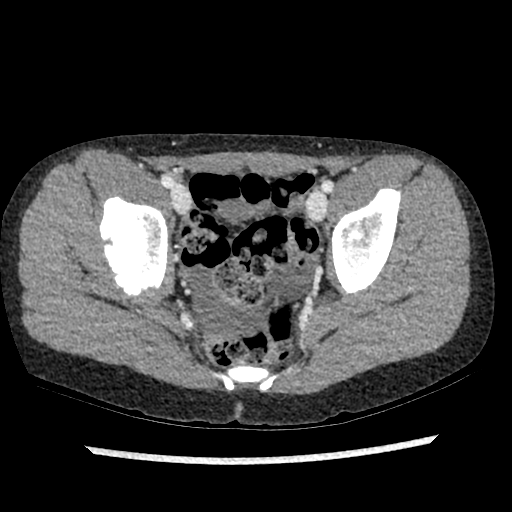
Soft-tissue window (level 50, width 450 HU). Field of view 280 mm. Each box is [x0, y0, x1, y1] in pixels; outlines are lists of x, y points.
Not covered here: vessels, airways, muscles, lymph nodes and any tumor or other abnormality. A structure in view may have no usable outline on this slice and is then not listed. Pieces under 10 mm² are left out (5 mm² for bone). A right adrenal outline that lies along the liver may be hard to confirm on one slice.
Axial CT, 9-year-old male, with intravenous contrast.
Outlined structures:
Small intestine: outline 200,171 219,174 254,172 263,175 268,181 271,207 245,223 229,224 218,213 199,208 193,203 187,182 193,173. The large intestine is at outline 298,172 312,173 316,177 304,211 321,234 317,261 306,276 298,281 276,283 259,305 240,309 218,292 207,269 181,265 177,228 185,212 197,209 214,214 235,234 273,207 272,176 287,178. The rectum is at outline 293,299 301,299 303,302 297,317 297,352 292,364 281,370 255,364 235,364 220,368 208,359 203,349 206,338 216,335 245,336 255,332 263,326 270,308. Bones at outline 113,197 155,208 161,213 167,229 167,257 163,279 157,287 148,287 136,295 128,294 117,284 104,254 104,247 109,241 101,236 100,223 104,203; outline 238,366 250,366 264,369 273,378 270,386 266,389 262,389 258,381 237,380 233,382 232,388 228,388 221,377 226,375 232,368; outline 384,188 399,193 399,207 389,253 381,270 369,285 355,292 347,292 338,280 334,267 333,231 344,215 367,205. Skin surface: outline 157,133 285,134 377,140 416,148 439,159 470,191 489,242 494,307 489,333 480,352 463,369 422,391 370,410 305,425 171,421 116,407 37,377 22,358 1,298 1,214 24,175 50,154 98,138.